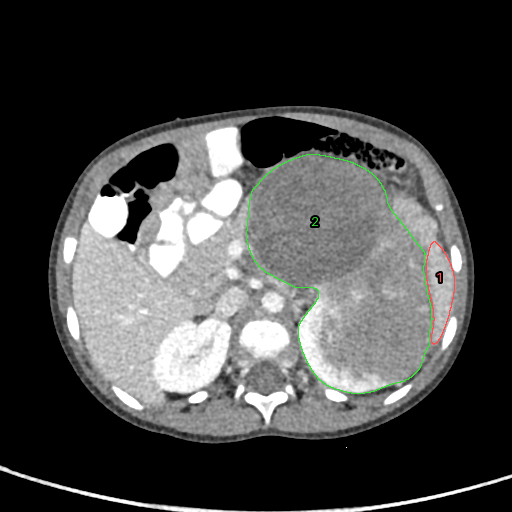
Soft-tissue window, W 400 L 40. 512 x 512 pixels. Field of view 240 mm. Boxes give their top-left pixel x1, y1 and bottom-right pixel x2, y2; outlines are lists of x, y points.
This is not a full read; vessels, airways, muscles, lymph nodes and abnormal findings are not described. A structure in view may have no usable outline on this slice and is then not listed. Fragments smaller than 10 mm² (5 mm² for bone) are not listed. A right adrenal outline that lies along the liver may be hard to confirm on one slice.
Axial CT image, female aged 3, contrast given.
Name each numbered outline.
1: spleen
2: left kidney
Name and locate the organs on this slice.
| Structure | Location |
|---|---|
| Liver | outline [86, 222, 99, 235, 120, 246, 160, 281, 197, 306, 190, 318, 178, 320, 163, 334, 155, 350, 151, 376, 164, 396, 160, 405, 149, 405, 102, 376, 89, 355, 73, 293, 74, 261] |
| Large bowel | outline [168, 141, 175, 142, 179, 148, 177, 174, 173, 180, 161, 183, 151, 191, 149, 201, 152, 211, 142, 222, 137, 247, 131, 252, 115, 240, 100, 234, 89, 222, 88, 213, 98, 189, 108, 176, 144, 148]; outline [263, 115, 288, 115, 353, 134, 399, 154, 406, 160, 407, 168, 402, 174, 385, 173, 346, 157, 324, 152, 300, 153, 267, 168, 255, 167, 243, 158, 238, 138, 245, 121] |
| Small bowel | outline [234, 126, 238, 127, 237, 149, 247, 167, 245, 193, 212, 235, 184, 247, 176, 270, 176, 290, 135, 256, 142, 226, 154, 212, 152, 193, 159, 186, 175, 181, 178, 176, 182, 162, 178, 140] |
| Right kidney | outline [209, 317, 224, 320, 231, 328, 227, 354, 219, 375, 210, 384, 192, 393, 180, 394, 163, 390, 153, 376, 154, 359, 161, 341, 179, 322, 190, 320, 199, 324] |
| Duodenum | outline [190, 246, 193, 247, 193, 256, 196, 259, 214, 270, 223, 270, 227, 277, 228, 287, 219, 295, 213, 311, 209, 314, 197, 315, 198, 304, 183, 293, 178, 284, 179, 267, 184, 257, 185, 249] |
| Pancreas | outline [246, 197, 244, 234, 243, 236, 232, 239, 227, 244, 226, 252, 229, 259, 229, 264, 222, 268, 211, 267, 195, 256, 195, 248, 218, 232, 223, 227, 226, 220, 238, 208]; outline [396, 197, 404, 197, 417, 202, 425, 208, 434, 218, 437, 224, 437, 237, 429, 242, 427, 249, 423, 248, 392, 207, 391, 200] |
| Left kidney | outline [306, 154, 347, 160, 371, 172, 385, 190, 390, 208, 425, 253, 423, 272, 432, 318, 429, 345, 419, 369, 404, 381, 370, 392, 351, 393, 319, 380, 308, 365, 298, 338, 298, 325, 318, 297, 318, 291, 312, 287, 294, 287, 265, 272, 250, 253, 246, 230, 252, 189, 276, 166] |
| Vertebral canal | x1=247 y1=361 x2=283 y2=393 |
| Spleen | x1=426 y1=241 x2=454 y2=344 |
| Bone | x1=63 y1=237 x2=76 y2=262; x1=67 y1=307 x2=79 y2=339; x1=113 y1=386 x2=142 y2=409; x1=189 y1=391 x2=207 y2=403; x1=240 y1=320 x2=289 y2=356; outline [288, 385, 291, 387, 292, 393, 288, 393, 287, 399, 281, 403, 278, 403, 273, 408, 269, 416, 269, 420, 267, 422, 262, 412, 256, 406, 249, 403, 245, 399, 245, 395, 249, 392, 254, 392, 262, 396, 268, 396, 279, 391, 285, 392, 286, 387]; x1=325 y1=389 x2=346 y2=401; x1=384 y1=385 x2=410 y2=404; x1=442 y1=317 x2=456 y2=348; x1=451 y1=246 x2=461 y2=271 |
| Body surface (skin) | outline [275, 107, 335, 108, 372, 116, 412, 136, 433, 157, 455, 195, 473, 256, 473, 303, 461, 348, 443, 378, 418, 403, 380, 425, 343, 439, 262, 436, 204, 445, 139, 427, 113, 413, 88, 390, 70, 364, 56, 332, 48, 295, 48, 260, 66, 199, 84, 169, 103, 150, 131, 134, 178, 118] |